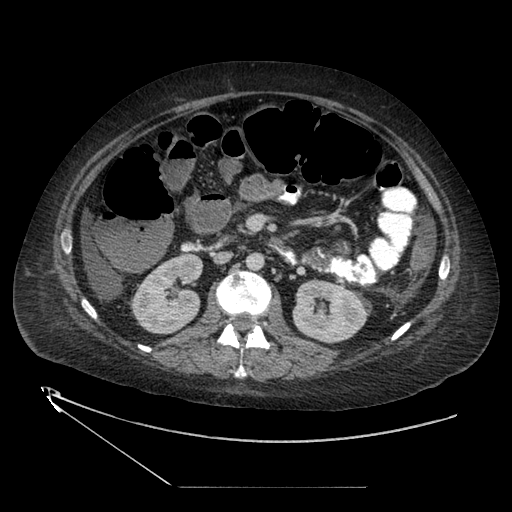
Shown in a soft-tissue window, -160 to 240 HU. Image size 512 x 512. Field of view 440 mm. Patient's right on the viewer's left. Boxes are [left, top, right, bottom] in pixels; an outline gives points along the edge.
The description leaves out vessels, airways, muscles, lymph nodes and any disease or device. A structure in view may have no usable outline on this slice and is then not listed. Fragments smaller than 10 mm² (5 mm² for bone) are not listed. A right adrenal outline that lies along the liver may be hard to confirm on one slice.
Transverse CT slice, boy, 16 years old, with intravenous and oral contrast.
On this slice:
| Organ or tissue | Where |
|---|---|
| Spinal canal | [235, 312, 251, 330] |
| Duodenum | outline 225,234 232,234 239,237 219,249 209,250 205,252 183,250 181,248 181,245 185,241 196,241 202,244 209,244; outline 261,240 275,240 293,248 298,255 298,260 296,264 292,266 286,263 278,255 267,249 261,243 |
| Small intestine | outline 201,111 211,112 224,122 235,125 246,151 242,160 242,169 230,182 224,181 217,169 220,145 214,142 202,148 193,175 184,187 175,191 166,181 162,168 164,152 156,146 154,138 164,129 171,129 176,134 182,135 185,131 185,120; [183, 191, 232, 235]; [237, 172, 302, 204]; outline 388,159 400,163 402,181 415,193 418,203 414,213 414,227 401,259 391,269 381,273 375,282 365,285 311,268 304,262 304,255 320,242 344,241 352,259 367,251 369,240 378,235 375,220 381,211 379,193 372,185 372,178 |
| Large intestine | outline 136,142 149,144 157,153 164,185 175,203 174,229 169,247 154,264 142,271 126,273 114,267 100,252 94,238 94,225 102,211 100,186 106,169 120,152; outline 291,98 308,99 324,110 337,112 371,130 384,148 380,162 364,176 333,186 310,185 298,170 284,177 269,174 248,149 240,131 240,121 264,103 281,106; [410, 229, 430, 271] |
| Right kidney | outline 182,254 195,254 202,263 199,277 192,283 184,283 178,290 182,293 189,288 197,293 199,296 197,313 185,325 173,332 158,334 147,331 139,324 132,311 134,295 143,280 154,269 |
| Left kidney | outline 313,279 330,282 351,291 363,306 367,319 347,339 323,342 304,334 296,327 292,315 296,304 296,292 301,284 |
| Skeleton | [60, 232, 72, 253]; outline 84,299 95,311 96,316 94,318 83,307 82,300; [138, 344, 151, 351]; [216, 271, 271, 314]; outline 229,323 233,326 233,330 240,344 237,347 224,345 218,341 224,328; [234, 365, 246, 376]; outline 255,324 261,328 266,341 270,345 267,349 260,347 246,347 245,345 247,335 252,332 253,326; outline 406,323 409,323 408,328 395,339 392,339 391,337 393,334; [438, 256, 449, 279] |
| Outer skin contour | outline 232,60 300,62 353,74 400,100 429,129 475,202 487,232 499,281 499,309 493,333 484,351 469,367 412,397 376,407 340,411 215,407 108,383 44,359 26,344 16,324 12,305 14,272 36,205 60,162 104,113 138,88 178,70 |